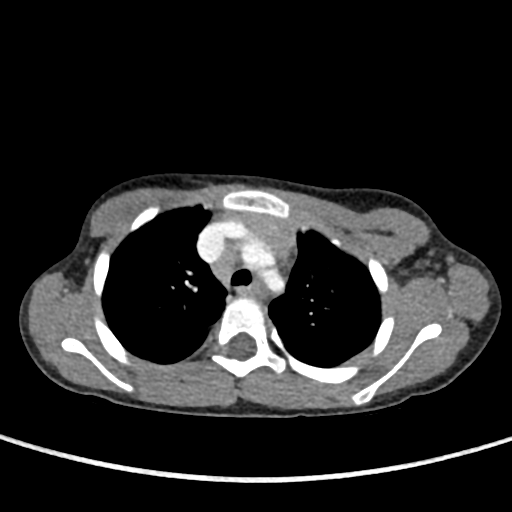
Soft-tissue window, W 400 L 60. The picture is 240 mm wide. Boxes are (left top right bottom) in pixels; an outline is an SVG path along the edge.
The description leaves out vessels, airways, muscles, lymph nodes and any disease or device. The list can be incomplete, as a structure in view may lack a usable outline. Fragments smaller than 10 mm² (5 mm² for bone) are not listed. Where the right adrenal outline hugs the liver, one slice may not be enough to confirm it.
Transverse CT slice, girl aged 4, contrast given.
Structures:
The right lung is at outline M197 207L208 217L195 236V252L225 291L223 307L218 317L205 326V336L188 355L162 363L133 353L116 336L104 310V288L112 257L131 235L163 214Z with a hole M178 258L184 266L196 269V274L190 279L200 284L196 294L183 286L186 276L177 264Z; area 28.0 cm². The thymus is at outline M225 210L247 212L283 220L290 227L293 235L288 249L282 252L268 245L239 220L213 218L216 214Z; area 3.3 cm². Vertebral canal at (232 336 253 358). Esophagus: (237 281 268 299). Left lung: outline M309 232H314L344 256L358 262L369 275L379 301V323L371 340L332 365H315L292 354L270 316V305L286 292L298 260L299 239Z; area 21.3 cm². Bone at outline M67 338H72L80 342L108 372L121 382L127 384L130 388L125 389L108 378L98 366L86 356L74 351L66 350L62 346V343Z; (94 254 108 292); outline M98 321L102 323L111 332L121 345L125 354L124 361H120L115 358L104 347L96 329V323Z; (133 208 156 227); outline M239 299L251 300L259 308L267 345L270 351L285 363L281 371H277L267 365H261L244 375H237L215 361L214 357L216 356L245 361L254 356L257 351L256 341L245 331L236 333L224 343L219 339L224 314L229 305Z; (224 191 287 216); (272 332 279 343); outline M290 359H294L303 364L316 368H354L355 372L343 381L338 383H329L319 381L300 373L292 367L289 362Z; outline M410 350L411 351L401 365L377 387L369 399L359 403L354 400L353 397L357 393L384 377Z; (369 260 387 290); (374 318 393 353); (412 324 441 348). The body surface (skin) is at outline M169 172L257 175L327 187L374 188L399 194L418 205L450 239L488 268L500 296L496 327L479 355L445 386L386 411L356 417L285 421L179 417L133 411L65 389L37 366L25 346L19 322L23 298L32 283L69 251L88 211L103 193L131 178Z.